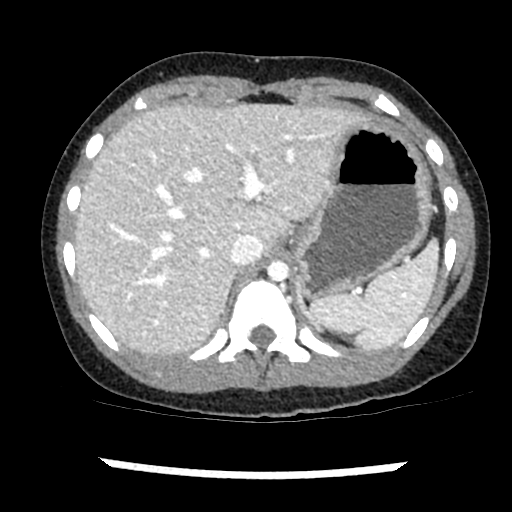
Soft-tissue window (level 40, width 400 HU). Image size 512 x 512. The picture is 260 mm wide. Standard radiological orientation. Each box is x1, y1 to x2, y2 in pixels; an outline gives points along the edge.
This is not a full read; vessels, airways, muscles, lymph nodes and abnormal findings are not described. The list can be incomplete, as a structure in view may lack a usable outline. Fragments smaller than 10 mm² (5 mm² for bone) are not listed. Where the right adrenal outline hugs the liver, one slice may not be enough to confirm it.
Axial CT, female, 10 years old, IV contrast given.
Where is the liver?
Outline [178, 105, 208, 108, 311, 107, 349, 111, 369, 118, 352, 123, 342, 131, 323, 194, 307, 216, 289, 227, 273, 251, 263, 255, 263, 241, 250, 232, 241, 233, 231, 241, 227, 256, 233, 266, 221, 291, 216, 323, 206, 339, 188, 351, 147, 353, 118, 339, 84, 296, 77, 274, 76, 228, 84, 184, 111, 139, 138, 114]; about 116.7 cm² on this slice.
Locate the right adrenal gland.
Outline [235, 269, 238, 269, 239, 271, 232, 280, 224, 312, 221, 313, 220, 307, 224, 290, 230, 274].
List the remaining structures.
- Spinal canal: outline [258, 326, 265, 326, 269, 328, 274, 334, 273, 339, 266, 346, 259, 346, 252, 343, 251, 341, 252, 332]
- Stomach: outline [368, 122, 400, 133, 422, 155, 430, 186, 427, 232, 420, 243, 393, 267, 349, 289, 308, 299, 295, 258, 298, 227, 316, 208, 331, 183, 345, 130]; about 42.0 cm² on this slice
- Left adrenal gland: outline [296, 281, 300, 282, 301, 296, 304, 306, 322, 327, 323, 331, 315, 327, 303, 314, 297, 300]
- Spleen: outline [432, 238, 436, 238, 438, 243, 433, 287, 416, 319, 393, 344, 375, 350, 361, 348, 355, 343, 357, 331, 330, 329, 319, 324, 311, 314, 310, 305, 321, 298, 337, 294, 361, 296, 372, 280, 416, 257]; about 17.5 cm² on this slice
- Skeleton: x1=63 y1=242 x2=75 y2=275; x1=67 y1=186 x2=80 y2=210; x1=86 y1=134 x2=103 y2=158; outline [91, 314, 100, 319, 100, 321, 109, 330, 117, 343, 118, 348, 116, 350, 111, 348, 97, 334, 89, 319, 89, 316]; x1=135 y1=98 x2=146 y2=109; outline [219, 329, 223, 329, 227, 333, 227, 338, 223, 345, 218, 350, 203, 359, 192, 359, 190, 356, 197, 350, 208, 344]; outline [251, 282, 268, 282, 280, 290, 294, 318, 294, 341, 308, 353, 307, 361, 292, 362, 285, 353, 279, 350, 268, 351, 267, 348, 275, 339, 276, 333, 264, 323, 254, 326, 249, 331, 247, 338, 256, 347, 254, 350, 244, 348, 234, 354, 232, 361, 222, 362, 218, 359, 220, 353, 231, 341, 228, 324, 238, 295]; outline [305, 327, 307, 327, 318, 340, 328, 345, 339, 354, 337, 356, 329, 356, 319, 353, 304, 344, 299, 336, 300, 331]; x1=375 y1=94 x2=398 y2=115; x1=403 y1=317 x2=428 y2=347; x1=426 y1=140 x2=443 y2=164; x1=443 y1=187 x2=458 y2=210; x1=444 y1=238 x2=456 y2=269
- Outer skin contour: outline [200, 51, 326, 56, 373, 64, 409, 83, 448, 124, 479, 177, 490, 229, 489, 272, 479, 329, 471, 348, 457, 364, 414, 391, 398, 397, 336, 411, 264, 418, 205, 415, 133, 401, 104, 389, 80, 367, 60, 329, 42, 263, 42, 216, 52, 177, 81, 124, 118, 85, 154, 62]